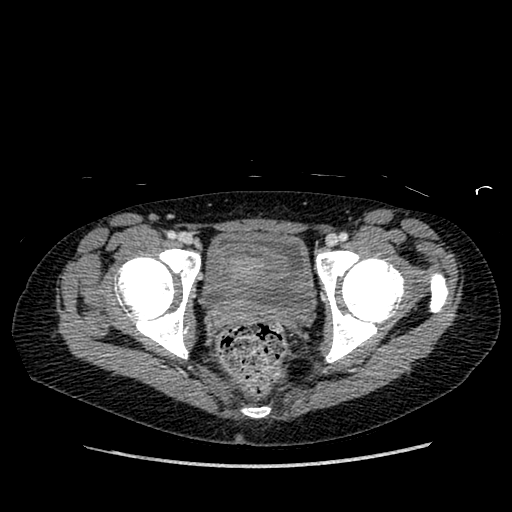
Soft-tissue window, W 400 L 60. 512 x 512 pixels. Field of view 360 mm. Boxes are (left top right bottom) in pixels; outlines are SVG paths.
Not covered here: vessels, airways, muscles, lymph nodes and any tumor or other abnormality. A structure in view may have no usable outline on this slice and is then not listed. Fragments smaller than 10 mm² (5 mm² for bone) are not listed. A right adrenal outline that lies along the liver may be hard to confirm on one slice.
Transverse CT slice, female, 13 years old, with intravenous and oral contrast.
On this slice:
Bladder at outline M230 232H265L301 239L307 250L313 285V311L307 316H298L252 307H205L201 294L208 249L216 236Z. Rectum: outline M245 319H263L274 323L286 341L281 376L272 391L258 401H252L241 393L234 379L220 363L215 349L219 331L227 324Z. Uterus with cervix at outline M244 255L253 256L261 259L265 264L264 270L259 274L246 279H237L231 276L227 269L228 262L232 258Z. Head of the right femur at outline M140 257L151 258L164 266L171 277L173 289L172 298L167 308L159 315L148 319L130 317L124 311L114 292V278L118 269L126 262Z. The head of the left femur is at outline M369 259L389 263L397 270L403 280V294L397 308L390 316L376 321L357 317L348 308L343 297V283L348 272L358 263Z; outline M435 275H440L444 279L446 286V295L441 307L438 310L433 311L430 307L432 298L431 283L432 278Z. Remaining bones: outline M173 248L192 251L200 257L199 270L188 294L182 321L183 344L187 350L186 358L167 350L144 335L136 327L138 320H148L162 313H171L180 306L183 294L182 277L159 258L161 252Z; outline M262 407H268L270 409L269 412L262 417H252L245 414L242 411L244 408Z; outline M338 250H347L357 254L358 262L350 269L348 268L342 275L336 277V286L334 288L335 304L343 315L353 314L361 320L369 321L377 330L350 352L339 359L329 362L326 360V356L332 347L333 320L328 296L317 271L316 258L320 253Z. The body surface (skin) is at outline M236 190H291L367 198L434 214L454 223L483 255L497 288L501 319L493 346L457 387L403 417L356 435L280 449L220 445L164 433L78 401L32 377L14 338V310L30 274L58 241L89 222L130 206Z.